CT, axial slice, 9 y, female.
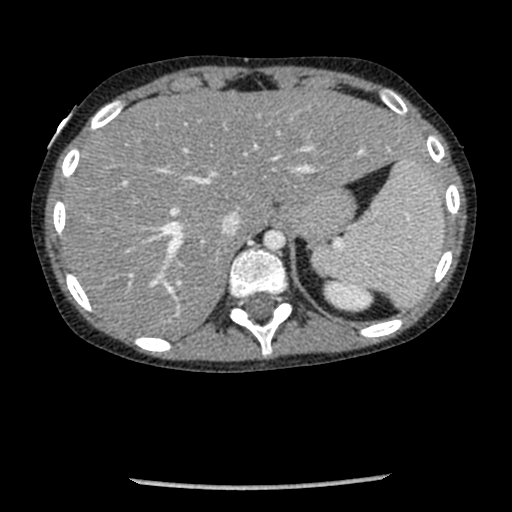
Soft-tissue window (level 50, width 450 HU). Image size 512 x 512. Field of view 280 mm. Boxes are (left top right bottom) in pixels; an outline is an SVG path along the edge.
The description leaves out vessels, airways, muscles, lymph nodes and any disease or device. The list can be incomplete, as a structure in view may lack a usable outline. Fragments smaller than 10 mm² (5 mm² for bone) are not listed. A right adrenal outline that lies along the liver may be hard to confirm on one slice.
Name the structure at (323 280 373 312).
Left kidney.
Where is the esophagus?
At (275 204 298 225); area 1.2 cm².
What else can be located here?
- Liver: outline M292 87L338 91L402 118L421 137L441 176L443 197L428 171L417 161L403 157L302 201H275L262 223L236 238L228 247L217 301L197 327L183 335L164 338L133 333L106 318L91 302L78 280L67 245L66 199L76 167L89 141L123 112L150 98L198 92L247 93Z; area 155.5 cm²
- Vertebral canal: (246 293 273 318)
- Stomach: (295 187 356 242); area 7.1 cm²
- Left adrenal: outline M312 254L317 267L326 276L322 277L315 271L311 263Z
- Spleen: outline M401 160L414 161L431 179L441 203L444 228L441 253L427 289L408 308L397 307L382 291L326 274L314 257V248L320 244L338 249L344 245L347 228L368 208L393 165Z; area 33.3 cm²
- Bone: (53 202 65 232); (62 149 79 176); outline M69 274L77 280L84 291L91 308L90 310L80 305L68 289L66 279Z; outline M115 102H118L121 105V111L104 125L93 129L91 126V122L96 114L109 104Z; (135 337 170 352); (230 250 285 295); outline M283 303L288 304L291 310L286 318L278 324L271 337L269 344L271 347V351L269 353L264 354L262 353V345L257 337L247 327L232 319V310L235 308H239L247 314V319L254 325L263 327L273 319L274 311Z; (361 320 401 337); outline M384 90L391 91L399 97L405 104L406 111L403 113H398L385 103L380 96Z; (427 136 444 162); (434 252 451 281); (445 185 459 213)
- Body surface (skin): outline M192 55L359 58L393 71L433 107L463 149L476 198L473 242L463 281L453 303L438 321L409 341L378 352L317 365L237 373L185 371L139 363L90 344L68 326L48 288L31 228L32 193L50 140L65 116L110 76L140 64Z